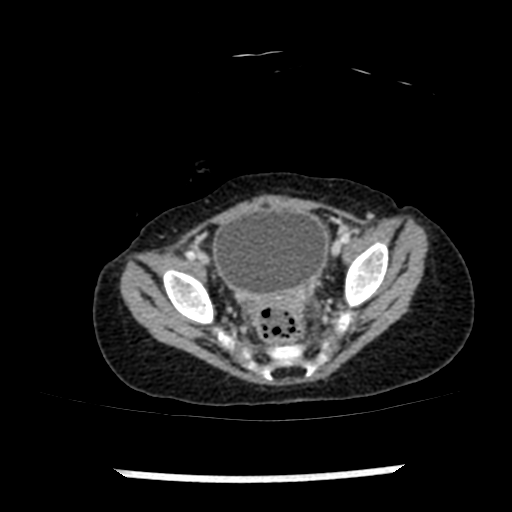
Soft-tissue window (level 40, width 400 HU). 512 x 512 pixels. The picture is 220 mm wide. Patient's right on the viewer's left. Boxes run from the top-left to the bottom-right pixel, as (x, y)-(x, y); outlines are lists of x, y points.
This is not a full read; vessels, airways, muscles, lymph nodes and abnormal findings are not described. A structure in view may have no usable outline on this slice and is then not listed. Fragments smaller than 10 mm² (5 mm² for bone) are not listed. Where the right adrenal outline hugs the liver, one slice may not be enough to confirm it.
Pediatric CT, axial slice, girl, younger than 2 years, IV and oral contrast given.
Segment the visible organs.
Bladder: outline (270, 205) (286, 206) (316, 216) (328, 237) (327, 257) (320, 274) (306, 285) (287, 293) (247, 298) (230, 288) (218, 273) (213, 237) (224, 221) (247, 210)
Rectum: (253, 303)-(302, 345)
Uterus with cervix: outline (297, 291) (303, 291) (304, 293) (303, 300) (298, 307) (291, 307) (282, 303) (269, 301) (260, 305) (252, 312) (246, 310) (247, 305) (254, 300) (278, 295) (288, 295)
Bone: (164, 270)-(212, 323); (262, 368)-(271, 379); outline (325, 342) (325, 352) (327, 360) (318, 369) (309, 375) (307, 375) (306, 368) (300, 364) (277, 364) (276, 360) (271, 353) (277, 347) (294, 347) (298, 345) (304, 345) (305, 348) (302, 352) (301, 358) (305, 361) (313, 361) (322, 351) (322, 346); (345, 243)-(387, 305)
Body surface (skin): outline (278, 172) (360, 184) (384, 194) (399, 208) (414, 208) (438, 227) (459, 255) (471, 287) (471, 325) (463, 342) (428, 373) (391, 387) (347, 397) (302, 396) (256, 403) (203, 403) (156, 395) (126, 382) (105, 355) (96, 331) (96, 297) (105, 269) (137, 240) (154, 219) (165, 212) (205, 198) (241, 176)